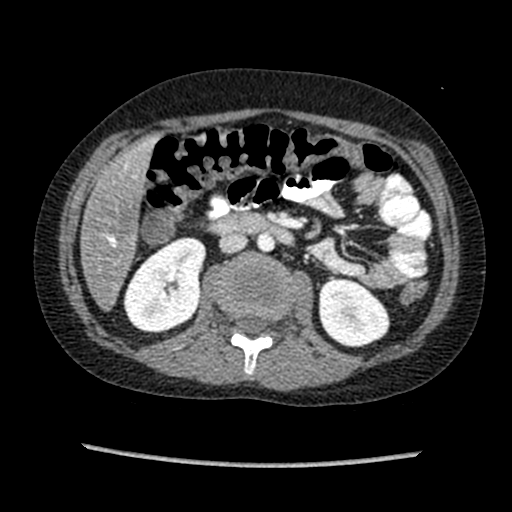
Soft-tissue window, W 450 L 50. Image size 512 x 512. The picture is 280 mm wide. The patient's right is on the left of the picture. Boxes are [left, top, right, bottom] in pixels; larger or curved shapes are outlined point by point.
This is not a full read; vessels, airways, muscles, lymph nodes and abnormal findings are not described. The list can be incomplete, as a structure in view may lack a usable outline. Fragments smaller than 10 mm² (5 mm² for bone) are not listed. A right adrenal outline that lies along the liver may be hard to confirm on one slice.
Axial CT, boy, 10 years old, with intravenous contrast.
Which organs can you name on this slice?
Liver, duodenum, small bowel, large bowel, right kidney and left kidney.
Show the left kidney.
Outline 335,279 358,283 382,304 389,321 388,328 382,337 364,345 347,346 326,332 318,312 319,295 323,285.
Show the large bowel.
Outline 254,122 286,131 302,126 317,134 333,134 355,144 368,140 391,152 395,165 386,173 372,173 354,168 344,153 333,152 302,170 289,171 282,176 252,171 241,173 228,181 218,181 201,197 191,199 185,206 182,219 174,226 176,234 173,238 157,246 147,245 142,237 147,210 145,188 158,139 163,135 195,134 211,126 240,127; [400, 280, 429, 305].
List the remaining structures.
- Liver: outline 153,136 157,139 141,191 133,255 113,304 106,311 96,303 82,269 80,244 86,206 96,183 110,165 126,151
- Duodenum: outline 241,211 255,212 264,216 273,223 288,229 295,236 295,241 291,245 286,245 280,242 270,233 266,232 248,233 245,231 233,231 222,235 216,235 211,233 206,228 209,223 222,216
- Small bowel: outline 331,155 345,156 351,167 346,178 331,189 345,213 342,218 330,217 286,199 232,209 217,216 210,213 212,195 238,177 249,174 271,176 280,183 288,174 300,174; outline 392,172 407,180 419,206 429,214 431,226 424,243 427,272 395,287 374,288 328,268 306,248 330,237 336,252 345,260 363,266 384,260 388,256 384,242 393,231 382,223 375,206 354,203 356,193 352,182 363,173 385,177
- Right kidney: outline 181,238 196,239 205,249 198,274 199,297 195,310 184,322 170,329 140,329 130,321 124,306 130,280 153,254
- Bone: outline 235,333 238,333 249,340 255,340 260,337 266,336 272,339 272,343 269,347 262,348 257,353 255,358 255,366 251,373 247,373 245,371 246,357 244,350 231,342 231,338; [251, 283, 265, 305]
- Body surface (skin): outline 220,68 313,72 356,80 406,103 430,124 445,143 463,172 479,208 485,241 485,282 480,312 469,339 450,364 431,380 394,397 355,405 298,407 254,399 177,399 131,391 103,381 75,362 55,339 38,301 33,254 38,215 57,170 88,132 130,98 170,78